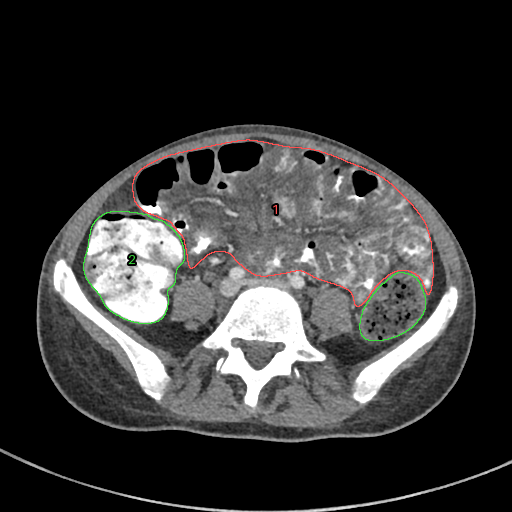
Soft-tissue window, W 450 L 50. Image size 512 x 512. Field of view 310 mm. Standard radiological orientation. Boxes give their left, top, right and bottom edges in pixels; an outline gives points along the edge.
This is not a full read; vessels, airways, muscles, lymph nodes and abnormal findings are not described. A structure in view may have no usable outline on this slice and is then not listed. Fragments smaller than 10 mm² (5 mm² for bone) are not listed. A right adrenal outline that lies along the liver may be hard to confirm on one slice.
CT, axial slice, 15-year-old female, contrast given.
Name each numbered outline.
1: small intestine
2: large intestine
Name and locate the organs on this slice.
- Large intestine: outline (110, 211) (137, 212) (162, 220) (182, 242) (184, 260) (176, 270) (174, 284) (167, 291) (165, 314) (158, 321) (138, 323) (116, 315) (104, 305) (85, 277) (83, 262) (91, 226) (99, 216); outline (397, 272) (411, 274) (419, 281) (425, 296) (423, 314) (411, 328) (397, 336) (383, 340) (365, 339) (359, 329) (362, 310) (376, 289); about 43.9 cm² on this slice
- Small intestine: outline (246, 139) (319, 150) (370, 170) (391, 183) (426, 224) (433, 262) (429, 294) (419, 277) (407, 270) (389, 274) (361, 305) (356, 306) (351, 293) (339, 285) (300, 270) (255, 275) (224, 251) (212, 252) (190, 268) (184, 240) (172, 224) (143, 211) (134, 201) (134, 176) (147, 164) (170, 154); about 115.7 cm² on this slice
- Skeleton: outline (60, 260) (63, 260) (71, 270) (82, 293) (100, 314) (134, 341) (156, 355) (167, 376) (159, 391) (161, 394) (159, 399) (145, 391) (138, 380) (128, 355) (120, 344) (65, 299) (62, 294) (63, 288) (61, 292) (55, 288) (53, 281) (54, 268); outline (259, 286) (277, 288) (293, 298) (299, 308) (307, 341) (325, 357) (322, 360) (296, 359) (290, 365) (289, 374) (274, 375) (262, 386) (253, 407) (244, 401) (247, 385) (242, 377) (216, 369) (218, 360) (222, 358) (225, 361) (228, 351) (221, 346) (206, 347) (203, 343) (224, 320) (238, 297) (246, 290) with a hole (233, 337) (279, 341) (285, 344) (285, 348) (264, 368) (254, 370) (241, 350) (230, 344); left=295, top=369, right=299, bottom=376; outline (451, 287) (457, 291) (456, 306) (437, 334) (402, 361) (378, 387) (370, 399) (362, 403) (357, 400) (354, 397) (354, 393) (357, 390) (356, 379) (360, 373) (367, 366) (395, 349) (415, 333) (435, 311)
- Outer skin contour: outline (246, 124) (305, 130) (361, 152) (416, 189) (438, 212) (459, 243) (475, 292) (471, 347) (461, 373) (448, 393) (411, 424) (370, 437) (300, 442) (218, 437) (180, 430) (125, 430) (105, 425) (82, 413) (51, 379) (38, 344) (36, 302) (44, 258) (63, 226) (99, 188) (129, 166) (182, 138) (215, 128)